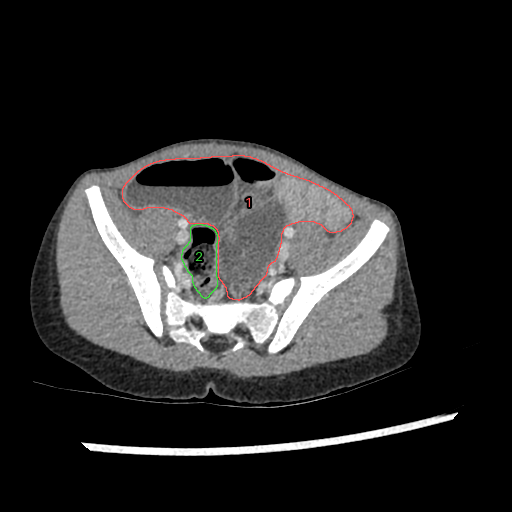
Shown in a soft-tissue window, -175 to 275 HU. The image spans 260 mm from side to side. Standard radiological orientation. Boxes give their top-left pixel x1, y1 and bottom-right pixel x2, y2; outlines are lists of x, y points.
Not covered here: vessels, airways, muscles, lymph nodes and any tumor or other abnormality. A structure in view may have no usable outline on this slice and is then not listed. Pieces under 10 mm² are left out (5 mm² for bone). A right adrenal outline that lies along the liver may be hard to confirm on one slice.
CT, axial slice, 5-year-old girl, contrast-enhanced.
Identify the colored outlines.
1: small intestine
2: large intestine
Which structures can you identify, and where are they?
Small intestine: outline [232, 155, 256, 158, 318, 184, 341, 198, 353, 214, 351, 223, 336, 232, 329, 232, 313, 221, 287, 225, 281, 234, 275, 261, 268, 266, 266, 275, 251, 293, 239, 300, 227, 296, 226, 288, 218, 277, 219, 237, 212, 225, 189, 223, 182, 215, 163, 207, 133, 209, 122, 198, 125, 183, 150, 163, 175, 158]. The large intestine is at outline [195, 224, 209, 226, 213, 228, 217, 234, 217, 286, 206, 298, 202, 297, 194, 287, 192, 276, 187, 271, 181, 259, 182, 250, 190, 240, 190, 227]. The bones are at outline [94, 185, 99, 188, 109, 216, 121, 236, 138, 253, 153, 260, 152, 268, 160, 286, 159, 314, 162, 332, 159, 336, 151, 330, 144, 319, 126, 273, 97, 230, 85, 192]; x1=162 y1=266 x2=178 y2=289; outline [284, 280, 291, 280, 293, 286, 283, 301, 273, 306, 277, 320, 270, 334, 262, 342, 255, 340, 249, 326, 242, 321, 237, 322, 225, 333, 210, 331, 203, 317, 198, 313, 187, 315, 181, 324, 171, 325, 167, 321, 166, 302, 170, 292, 194, 305, 234, 303, 272, 305, 269, 300, 271, 289, 276, 283]; outline [180, 328, 184, 328, 187, 332, 191, 332, 194, 330, 196, 332, 203, 332, 204, 334, 199, 339, 199, 343, 203, 350, 198, 349, 188, 341, 177, 341, 171, 335, 170, 332, 172, 330, 178, 330]; x1=233 y1=341 x2=243 y2=350; outline [376, 219, 383, 222, 389, 229, 377, 249, 358, 269, 321, 297, 286, 345, 275, 352, 270, 352, 269, 346, 278, 325, 297, 293, 301, 281, 308, 276, 320, 274, 341, 261, 364, 238]. Skin surface at outline [204, 139, 244, 142, 275, 150, 382, 203, 394, 214, 403, 237, 420, 320, 417, 346, 403, 365, 369, 383, 299, 404, 254, 405, 216, 397, 147, 400, 102, 385, 43, 342, 31, 313, 31, 277, 48, 224, 71, 185, 91, 170, 133, 162, 176, 144].